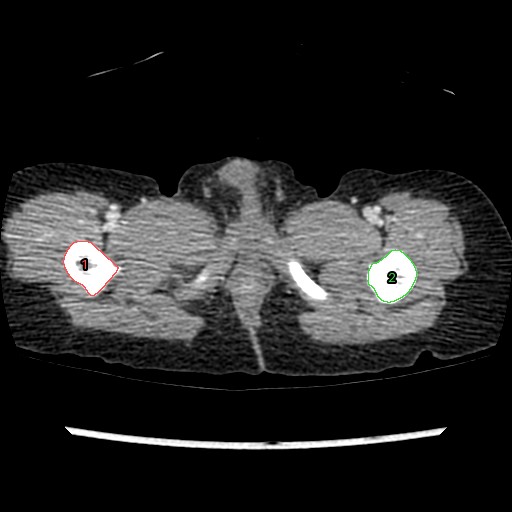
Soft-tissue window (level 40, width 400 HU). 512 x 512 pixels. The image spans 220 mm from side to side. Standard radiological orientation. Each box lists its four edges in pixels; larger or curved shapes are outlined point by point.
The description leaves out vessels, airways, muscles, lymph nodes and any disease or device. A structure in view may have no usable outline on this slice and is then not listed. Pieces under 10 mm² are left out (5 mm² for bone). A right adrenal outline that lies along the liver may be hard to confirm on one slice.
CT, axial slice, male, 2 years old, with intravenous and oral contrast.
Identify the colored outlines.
1: right proximal femur
2: left proximal femur
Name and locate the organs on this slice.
- Right proximal femur: outline (76, 241) (91, 242) (118, 267) (112, 277) (94, 295) (90, 295) (81, 284) (74, 281) (67, 273) (63, 264) (64, 255) (67, 249)
- Left proximal femur: outline (395, 249) (403, 252) (411, 260) (416, 270) (416, 277) (411, 288) (405, 295) (394, 301) (387, 302) (381, 300) (374, 289) (368, 284) (368, 270) (372, 263) (377, 262) (391, 250)
- Other bones: left=196, top=271, right=207, bottom=283; outline (291, 261) (297, 262) (304, 273) (325, 292) (326, 295) (324, 299) (317, 299) (311, 297) (297, 284) (289, 269) (288, 264)
- Skin surface: outline (228, 157) (276, 160) (319, 189) (329, 188) (351, 172) (363, 169) (389, 172) (437, 169) (472, 182) (510, 226) (510, 303) (493, 341) (469, 355) (423, 359) (388, 371) (337, 377) (289, 377) (135, 369) (83, 357) (38, 353) (17, 340) (1, 303) (4, 299) (0, 239) (4, 212) (1, 208) (19, 173) (37, 164) (69, 162) (124, 170) (170, 185) (199, 164)